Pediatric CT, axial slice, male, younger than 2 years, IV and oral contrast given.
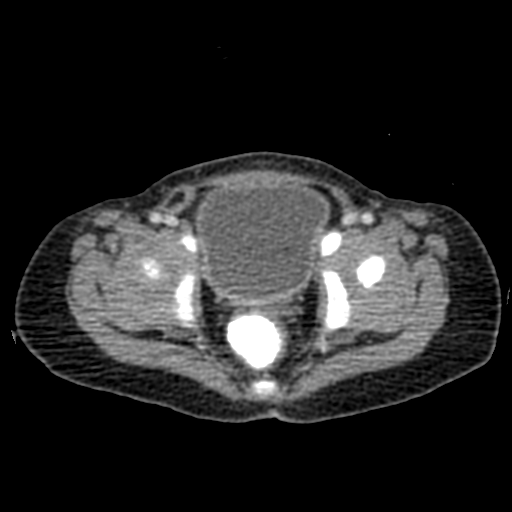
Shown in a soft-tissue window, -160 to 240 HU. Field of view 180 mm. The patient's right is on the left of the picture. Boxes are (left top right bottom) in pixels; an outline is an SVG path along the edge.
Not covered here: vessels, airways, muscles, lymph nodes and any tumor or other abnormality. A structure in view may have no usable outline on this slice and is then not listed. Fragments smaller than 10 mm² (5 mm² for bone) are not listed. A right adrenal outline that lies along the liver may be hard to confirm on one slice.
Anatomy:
The upper right femur is at (139 255 162 278). The bladder is at outline M246 182H283L303 186L321 194L329 204L309 279L289 299L239 302L216 294L208 283L197 232L201 202L217 188Z. Rectum at outline M246 308L273 311L283 319L287 327L288 342L285 353L279 364L269 371L253 373L247 370L233 357L228 348L225 338V325L228 316L236 310Z. The upper left femur is at outline M371 253L381 254L385 258L386 268L383 276L378 282L371 286L365 287L358 281L355 272V267L361 260Z. Remaining bones: (175 274 193 320); (182 236 195 251); (321 232 340 255); outline M325 271H332L337 274L346 292V300L349 305V314L347 317V321L344 325L334 328L328 327L326 323L328 311V291L323 275Z. Body surface (skin): outline M256 151L292 153L321 160L386 194L440 204L462 215L483 241L504 295L498 332L486 358L470 372L423 395L356 415L312 423L221 422L79 385L51 371L26 348L14 324L16 293L30 257L54 225L82 208L133 193L181 168Z.